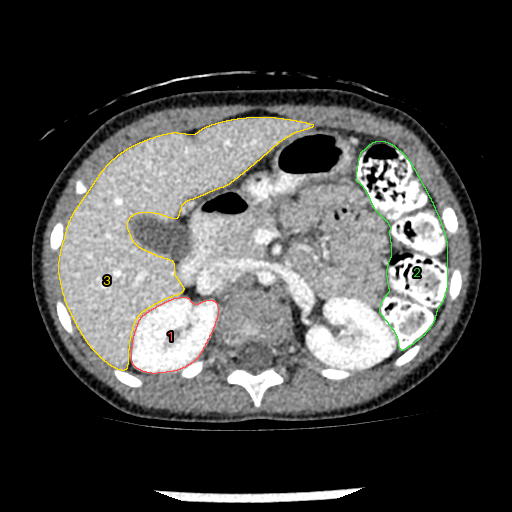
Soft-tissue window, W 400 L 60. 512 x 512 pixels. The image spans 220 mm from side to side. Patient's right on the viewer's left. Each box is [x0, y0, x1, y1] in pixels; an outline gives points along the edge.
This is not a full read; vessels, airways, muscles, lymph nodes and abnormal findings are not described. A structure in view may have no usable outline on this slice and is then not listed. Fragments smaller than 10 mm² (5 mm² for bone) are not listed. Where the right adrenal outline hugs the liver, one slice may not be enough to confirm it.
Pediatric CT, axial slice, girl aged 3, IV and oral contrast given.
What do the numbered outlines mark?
1: right kidney
2: large intestine
3: liver
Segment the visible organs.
Liver: outline 246,117 283,118 313,126 280,141 229,184 186,201 177,218 152,212 139,212 129,218 127,228 133,241 149,252 172,260 174,273 184,289 137,317 129,341 127,368 121,370 111,366 87,343 62,293 58,261 70,217 100,172 127,148 162,134 194,134 211,124
Gallbladder: [129, 214, 187, 259]
Right kidney: outline 178,297 187,297 195,304 205,300 217,303 217,319 203,350 193,362 177,370 151,373 136,368 131,361 131,348 138,320 149,310
Duodenum: outline 229,188 237,189 253,208 225,225 218,232 211,254 195,274 195,283 187,286 180,279 177,267 189,251 188,217 204,199; [282, 249, 319, 280]
Pancreas: outline 256,211 267,211 275,217 277,225 276,230 258,227 251,233 252,241 255,244 267,247 268,257 263,258 252,255 215,256 213,254 218,243 220,232 236,220
Stomach: outline 322,129 341,134 352,145 355,159 347,174 306,185 292,195 269,197 257,204 245,197 240,190 242,180 256,170 270,170 272,157 281,144 302,132
Small intestine: outline 343,182 352,182 363,191 387,228 388,244 382,261 385,290 375,307 358,297 342,294 320,298 308,283 330,260 327,234 321,229 313,229 288,237 278,221 278,200 294,196 312,185
Left kidney: outline 334,296 353,298 368,305 393,333 397,343 396,349 381,361 360,370 336,369 320,361 308,348 304,338 307,330 315,325 327,326 336,336 343,329 343,325 328,322 323,313 324,303
Large intestine: outline 375,141 394,145 410,161 433,202 447,241 447,288 443,301 430,328 403,350 400,350 394,331 379,312 380,303 389,291 386,269 391,256 390,227 355,179 360,152
Bones: [50, 223, 63, 249]; [57, 302, 72, 332]; [114, 370, 141, 387]; [182, 362, 202, 378]; outline 270,369 272,369 278,374 283,380 279,384 269,386 264,391 258,406 255,405 252,397 243,386 239,384 230,383 227,380 228,376 236,370 243,370 256,376; [322, 369, 348, 379]; [396, 346, 419, 365]; [442, 208, 457, 232]; [449, 270, 461, 299]
Skin surface: outline 289,86 341,88 396,106 419,121 445,153 469,196 480,237 480,280 465,329 446,358 416,386 386,405 352,417 305,422 179,423 136,417 113,407 67,366 54,346 38,308 32,280 32,243 48,192 88,137 108,118 129,106 188,90